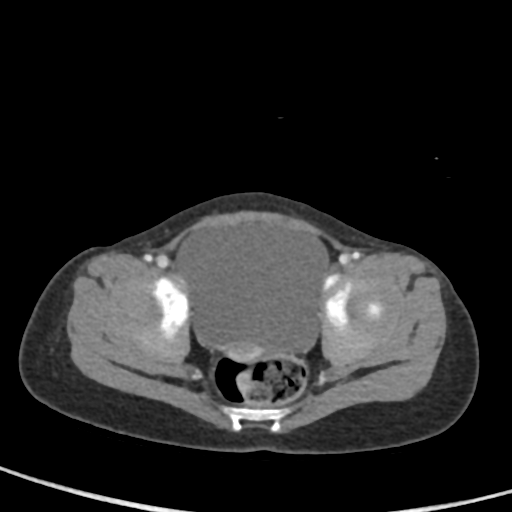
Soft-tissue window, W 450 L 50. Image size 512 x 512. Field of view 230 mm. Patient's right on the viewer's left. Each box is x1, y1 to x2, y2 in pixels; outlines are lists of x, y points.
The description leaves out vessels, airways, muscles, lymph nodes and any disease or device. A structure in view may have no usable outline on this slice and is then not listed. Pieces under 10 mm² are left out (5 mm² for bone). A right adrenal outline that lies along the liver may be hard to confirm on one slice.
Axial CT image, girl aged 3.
Outlined structures:
| Organ or tissue | Where |
|---|---|
| Urinary bladder | outline [242, 223, 265, 223, 306, 232, 324, 246, 328, 265, 320, 293, 319, 333, 308, 350, 268, 352, 248, 341, 237, 341, 214, 349, 203, 345, 196, 337, 188, 289, 178, 270, 180, 244, 194, 231] |
| Rectum | outline [264, 353, 303, 359, 309, 369, 309, 378, 303, 392, 293, 401, 271, 407, 239, 405, 223, 399, 213, 381, 212, 369, 215, 362, 222, 356, 252, 361] |
| Uterus and cervix | x1=224 y1=342 x2=261 y2=360 |
| Left femoral head | x1=367 y1=302 x2=381 y2=319 |
| Other bones | x1=155 y1=279 x2=187 y2=334; outline [228, 408, 241, 408, 248, 410, 286, 409, 287, 411, 277, 418, 268, 417, 254, 419, 243, 417, 238, 421, 239, 426, 235, 427, 231, 417, 226, 412]; x1=273 y1=423 x2=278 y2=429; x1=327 y1=277 x2=334 y2=285; x1=327 y1=290 x2=347 y2=325 |
| Skin surface | outline [242, 192, 269, 193, 312, 206, 368, 234, 415, 250, 445, 275, 471, 318, 479, 359, 473, 395, 454, 423, 427, 439, 373, 451, 329, 455, 230, 453, 156, 443, 101, 429, 51, 409, 28, 390, 19, 367, 22, 336, 40, 295, 64, 264, 88, 249, 131, 236, 198, 203] |